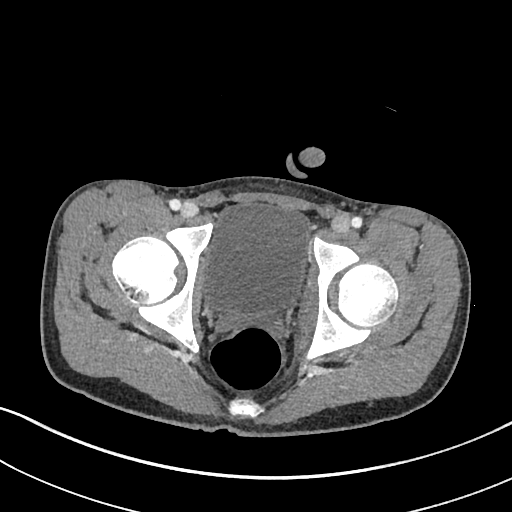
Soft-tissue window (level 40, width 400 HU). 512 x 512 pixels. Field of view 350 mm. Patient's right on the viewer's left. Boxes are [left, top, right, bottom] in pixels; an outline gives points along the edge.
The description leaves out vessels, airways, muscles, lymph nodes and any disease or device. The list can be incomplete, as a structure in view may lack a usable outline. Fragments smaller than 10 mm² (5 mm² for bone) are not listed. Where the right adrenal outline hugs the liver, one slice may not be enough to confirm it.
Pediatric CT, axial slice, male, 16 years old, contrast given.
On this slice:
| Label | Position |
|---|---|
| Urinary bladder | outline 242,202 292,209 309,220 303,281 294,302 280,311 240,316 213,309 205,301 205,269 218,214 226,206 |
| Rectum | outline 248,325 262,326 277,338 283,355 283,365 277,377 267,386 254,393 246,394 231,391 215,378 208,362 208,353 211,346 220,338 |
| Right femoral head | outline 140,236 162,240 173,250 179,261 172,270 177,280 171,293 164,299 149,304 138,304 129,300 119,287 112,271 112,262 117,252 126,243 |
| Left femoral head | outline 363,264 372,264 383,268 392,277 398,290 398,299 393,313 384,321 372,326 361,326 350,321 339,309 339,284 341,279 349,270 |
| Other bones | outline 205,224 211,225 211,234 198,257 191,296 191,321 197,344 197,350 194,351 169,332 145,319 140,314 139,308 142,305 154,304 178,294 186,282 188,272 184,258 166,235 176,228 191,228; [231, 403, 255, 415]; outline 316,238 330,244 344,246 357,256 357,261 334,274 327,286 326,301 330,310 342,321 356,329 365,327 369,332 359,343 310,358 308,351 314,337 320,301 318,287 320,270 314,254 314,240 |
| Skin surface | outline 308,149 315,149 321,154 319,163 305,172 305,177 313,184 355,200 407,206 430,214 452,230 465,251 471,279 465,338 450,378 431,401 406,415 356,431 288,439 248,439 225,431 189,431 134,417 77,393 54,378 44,360 40,339 42,275 52,223 63,202 74,191 92,182 114,179 139,180 162,186 194,186 238,176 276,178 285,175 291,162 |